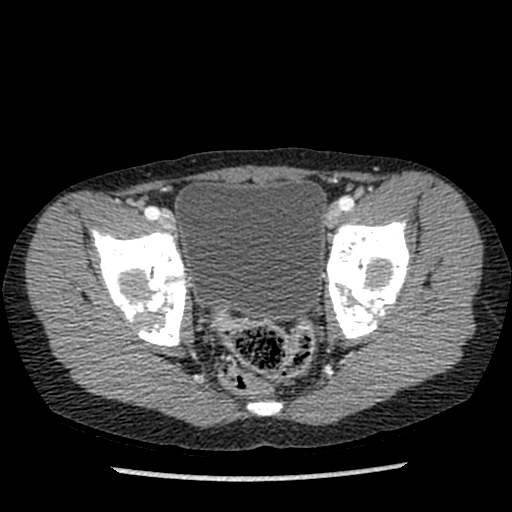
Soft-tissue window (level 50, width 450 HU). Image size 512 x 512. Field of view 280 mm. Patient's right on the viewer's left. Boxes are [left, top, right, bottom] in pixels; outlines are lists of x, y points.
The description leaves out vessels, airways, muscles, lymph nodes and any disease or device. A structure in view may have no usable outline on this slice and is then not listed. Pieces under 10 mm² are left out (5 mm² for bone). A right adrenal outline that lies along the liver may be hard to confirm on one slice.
Transverse CT slice, 12 y, boy, IV and oral contrast given.
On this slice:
Urinary bladder at outline 295,180 316,184 325,198 321,279 314,303 295,315 275,318 203,306 192,289 176,219 176,199 181,190 196,183 264,185. Large intestine: outline 220,311 240,319 268,321 288,333 300,318 309,318 314,329 314,348 309,368 292,379 283,380 269,377 242,363 223,344 216,330 214,316. Rectum: [217, 363, 273, 397]. Bones: outline 93,230 120,240 155,232 173,239 184,268 182,278 186,290 177,344 159,345 138,335 144,328 149,333 155,324 162,328 166,313 160,307 156,311 146,308 129,317 124,305 114,301 100,267 101,259; [248, 402, 281, 415]; outline 392,222 405,224 404,240 400,246 407,253 403,277 393,302 384,306 385,312 381,317 373,318 376,320 375,329 348,338 336,319 328,288 327,264 333,238 343,225 383,226. Skin surface: outline 283,147 386,156 416,162 451,180 487,215 510,256 510,298 489,359 468,396 454,407 421,422 348,443 309,449 237,452 198,451 145,443 86,427 57,413 44,399 26,368 1,298 1,276 14,243 28,222 61,191 100,174 199,152.